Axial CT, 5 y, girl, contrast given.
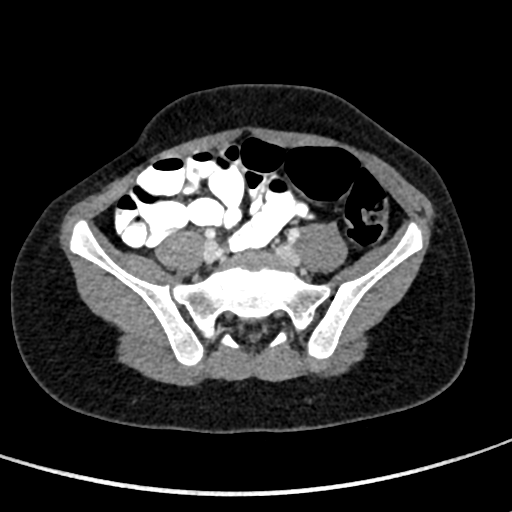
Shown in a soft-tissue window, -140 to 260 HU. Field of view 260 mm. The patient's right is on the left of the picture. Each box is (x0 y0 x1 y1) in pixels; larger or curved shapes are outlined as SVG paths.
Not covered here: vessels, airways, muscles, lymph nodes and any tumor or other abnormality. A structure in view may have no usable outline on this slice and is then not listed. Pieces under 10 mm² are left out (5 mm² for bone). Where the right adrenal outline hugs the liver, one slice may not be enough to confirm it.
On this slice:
Small intestine: outline M248 134L285 145L282 173L295 194L316 211V219L294 217L259 249L231 251L220 240L217 229L205 225L179 227L167 233L153 247H147L150 225L130 191L131 184L140 173L160 158H181L198 150L229 144Z. The large intestine is at (114 192 148 248); outline M294 144L345 148L380 180L389 197V215L387 230L375 245L362 248L345 236L346 220L341 201L316 203L292 188L284 174L283 163Z. Bones: outline M79 222L87 225L98 245L117 266L151 284L173 289L201 282L231 268L254 272L269 269L289 272L307 284L323 286L328 294L313 307L309 322L302 328L295 325L284 309L258 317H244L224 310L215 316L210 335L200 329L186 305L178 303L176 307L180 316L202 348L198 361L188 365L177 358L158 318L137 292L111 272L71 249L72 233Z; (224 337 234 345); (275 334 284 343); outline M413 224L421 234V246L364 292L351 311L332 352L325 357L312 355L308 349L310 339L326 314L338 289L344 283L355 280L378 266L394 250L409 226Z. Skin surface at outline M237 83L298 84L331 92L353 104L419 153L441 176L469 243L475 273L476 306L465 363L455 380L434 398L399 413L332 428L215 435L136 428L82 415L53 399L28 371L12 328L10 289L20 248L41 213L60 193L119 152L170 102L198 90Z.